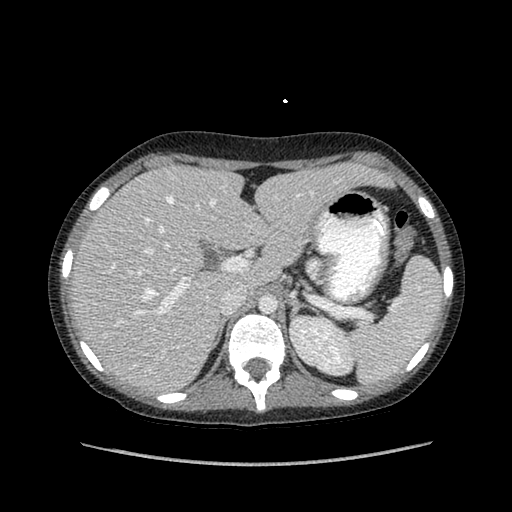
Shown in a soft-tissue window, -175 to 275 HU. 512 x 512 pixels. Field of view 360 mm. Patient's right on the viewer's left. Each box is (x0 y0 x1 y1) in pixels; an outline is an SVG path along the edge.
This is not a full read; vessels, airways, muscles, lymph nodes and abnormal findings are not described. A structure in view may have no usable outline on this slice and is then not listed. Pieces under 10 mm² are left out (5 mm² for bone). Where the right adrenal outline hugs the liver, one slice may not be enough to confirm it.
Axial CT image, female aged 13, IV and oral contrast given.
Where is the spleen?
Outline M416 255L429 259L440 276L441 298L435 319L423 341L400 368L379 381L361 383L357 377L351 334L382 318L400 294L408 261Z.
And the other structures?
Liver: outline M335 163L373 168L387 175L395 186L355 185L336 193L314 213L299 255L283 268L275 280L256 288L227 291L219 303V320L205 359L186 386L169 392L146 391L123 381L105 366L80 329L73 301V278L82 242L92 222L124 184L166 166L222 170L243 177L239 196L253 205L254 192L265 180Z with a hole M209 244L216 245L222 252L220 264L212 271L205 270L199 262L201 250Z
Gallbladder: outline M209 245L216 246L221 252V259L219 264L212 270L205 269L200 262L202 250Z
Right adrenal: outline M223 319H225V323L219 340L216 345L213 348H211Z
Vertebral canal: outline M254 358H260L264 360L266 363V371L261 376H253L249 373L247 369L248 362Z
Left kidney: outline M298 316L324 317L342 329L349 341L353 357V367L347 374L330 375L301 359L289 338L290 323Z
Left adrenal: outline M293 298H297L299 302L314 307L318 311V313L317 314L311 309L303 306L298 310L296 314L291 317L290 314L293 306Z
Pancreas: (301 279 311 291); outline M365 311L370 312L373 319L369 324L359 326L356 324L355 319Z
Small bowel: outline M314 256L318 257L322 261L321 274L316 281L312 280L308 276L305 269L306 261Z
Stomach: outline M349 190L369 195L382 207L388 219L389 249L385 269L375 288L363 299L346 304L331 301L324 295L322 275L326 262L311 243V231L320 210L333 198Z
Large bowel: outline M399 209H405L409 213V223L412 226L415 235L413 244L407 257L398 266L394 264V238L396 235V230L394 226V215L395 212Z
Bone: outline M69 250L72 252V264L69 273L66 276H64L62 273V264L64 260L63 258Z; outline M81 342H84L93 352L102 367L101 370H98L87 358L81 348Z; outline M103 187L108 189V196L96 209H91L89 205L92 198Z; outline M175 392L183 393L185 394V397L173 403H165L158 399V396L162 394Z; outline M250 314L265 316L278 325L284 345L283 359L278 368L279 378L268 386L264 396L265 407L261 410L257 408L251 391L234 377L235 369L229 359L230 334L235 324Z with a hole M256 356L268 359L271 364L265 378L259 383L251 380L249 374L242 369V366L251 357Z; outline M336 389H350L353 390L357 395L351 400H342L332 393Z; outline M425 343L428 345V348L423 357L411 369L408 370L406 368L410 360Z; outline M421 197L424 198L431 206L434 213L433 217H428L422 211L418 201V199Z; outline M447 267L450 269L452 273V289L450 294L447 296L443 290V273Z
Body surface (skin): outline M186 130L258 137L354 132L385 142L420 174L445 207L455 227L463 258L465 289L453 337L437 365L415 390L393 405L348 417L244 427L183 423L139 415L101 395L82 378L60 342L48 299V270L58 232L80 194L121 156L151 138Z